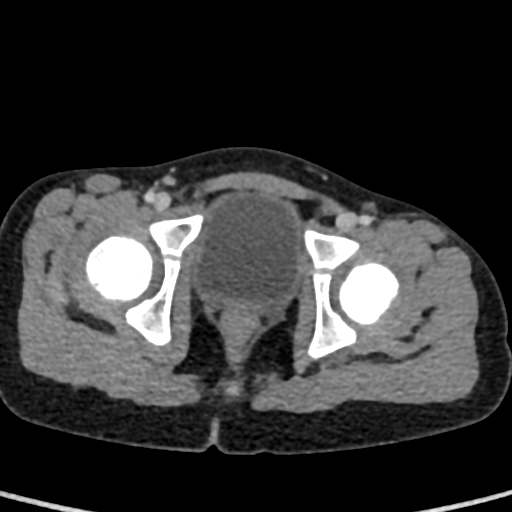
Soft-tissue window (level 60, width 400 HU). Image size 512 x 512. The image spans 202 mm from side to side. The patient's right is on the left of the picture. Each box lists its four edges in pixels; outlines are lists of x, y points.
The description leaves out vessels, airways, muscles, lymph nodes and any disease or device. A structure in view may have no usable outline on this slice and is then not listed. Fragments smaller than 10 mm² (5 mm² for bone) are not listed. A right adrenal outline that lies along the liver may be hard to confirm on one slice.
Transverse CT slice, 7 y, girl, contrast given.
Anatomy:
- Right femoral head: outline (115, 237) (129, 238) (138, 243) (148, 253) (151, 261) (147, 284) (139, 294) (130, 299) (110, 298) (103, 295) (90, 280) (86, 268) (87, 260) (92, 251) (102, 242)
- Urinary bladder: outline (235, 192) (276, 196) (287, 201) (297, 212) (300, 274) (295, 292) (283, 302) (244, 304) (219, 301) (202, 295) (194, 285) (194, 265) (209, 209) (217, 198)
- Rectum: left=219, top=311, right=259, bottom=349
- Left femoral head: outline (369, 263) (376, 263) (387, 268) (397, 282) (397, 289) (394, 297) (377, 319) (371, 323) (361, 323) (344, 311) (340, 301) (340, 290) (349, 273) (354, 268)
- Other bones: outline (165, 258) (178, 260) (179, 269) (173, 288) (169, 311) (170, 338) (166, 343) (156, 345) (129, 324) (125, 315) (130, 308) (147, 299) (153, 298) (159, 292) (165, 276); left=150, top=215, right=202, bottom=256; left=305, top=230, right=358, bottom=269; outline (315, 273) (329, 274) (329, 306) (331, 310) (355, 332) (355, 341) (353, 343) (319, 357) (312, 357) (308, 353) (314, 337) (316, 325) (317, 305) (314, 287)
- Skin surface: outline (232, 146) (269, 148) (314, 162) (366, 188) (432, 214) (466, 240) (485, 261) (510, 302) (510, 307) (507, 307) (511, 348) (511, 385) (507, 393) (510, 397) (480, 421) (454, 431) (381, 447) (315, 455) (228, 455) (142, 449) (47, 429) (1, 407) (1, 211) (31, 184) (56, 172) (92, 166) (154, 164)